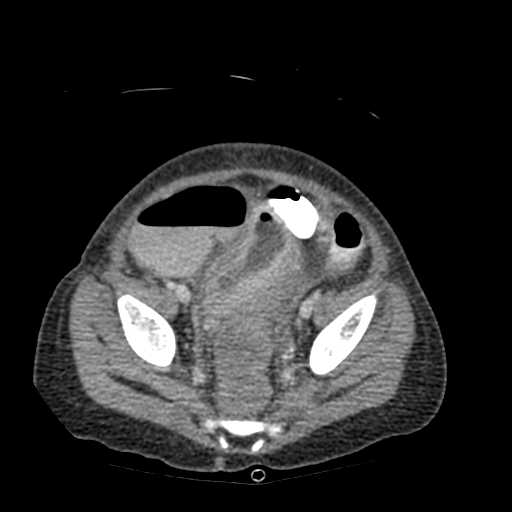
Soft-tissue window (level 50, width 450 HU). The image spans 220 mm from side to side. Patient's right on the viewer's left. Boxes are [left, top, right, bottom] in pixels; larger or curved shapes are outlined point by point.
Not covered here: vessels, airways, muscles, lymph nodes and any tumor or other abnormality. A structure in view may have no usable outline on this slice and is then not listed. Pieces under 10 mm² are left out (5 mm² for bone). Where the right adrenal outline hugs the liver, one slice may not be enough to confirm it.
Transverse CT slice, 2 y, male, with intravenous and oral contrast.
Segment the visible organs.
Large intestine: outline 206,183 234,184 243,191 249,201 249,211 242,230 229,243 216,243 191,277 162,279 140,269 127,249 130,226 136,213 152,200 173,190
Urinary bladder: outline 260,205 272,209 287,226 297,248 297,258 279,279 237,311 213,312 204,303 208,272 214,261 233,247 244,231 251,212
Rectum: outline 237,314 262,318 269,327 274,347 273,358 267,370 271,394 264,409 252,416 223,413 217,408 214,398 216,337 223,324
Small intestine: outline 272,181 302,188 343,208 356,218 365,235 365,248 352,275 345,278 326,276 322,272 322,266 327,247 298,238 272,206 259,202 265,187
Skeleton: outline 127,294 159,314 171,328 174,335 175,351 171,361 166,366 157,366 150,363 139,356 129,344 118,309 118,300; [205, 421, 215, 431]; [219, 420, 265, 435]; [254, 442, 260, 448]; [270, 426, 278, 432]; outline 371,295 375,298 373,313 365,331 353,349 333,369 324,374 318,374 313,371 309,359 312,346 318,335 351,305
Outer skin contour: outline 240,141 282,145 326,162 351,180 392,227 432,308 445,349 443,397 435,414 419,429 345,457 308,467 200,473 170,467 85,439 70,430 43,397 34,376 34,357 44,311 55,288 78,260 106,215 143,177 174,156 200,146